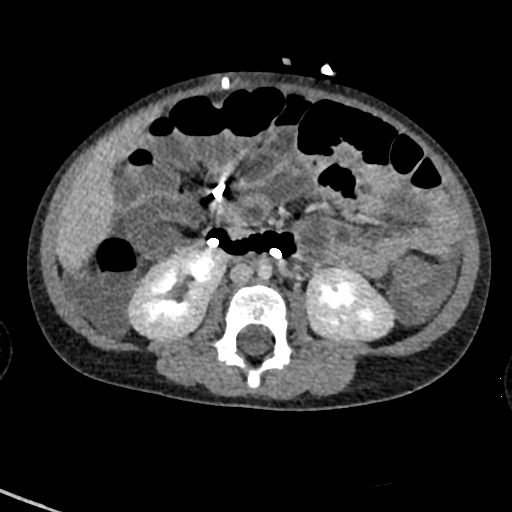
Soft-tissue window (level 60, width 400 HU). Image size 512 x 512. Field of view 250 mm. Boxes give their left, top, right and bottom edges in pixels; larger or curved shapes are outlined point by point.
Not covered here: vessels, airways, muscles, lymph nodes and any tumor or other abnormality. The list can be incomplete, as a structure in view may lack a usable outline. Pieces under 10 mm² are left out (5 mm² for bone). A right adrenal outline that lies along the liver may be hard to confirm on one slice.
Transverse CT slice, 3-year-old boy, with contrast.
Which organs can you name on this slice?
Liver, large intestine, gallbladder, right kidney, duodenum, small intestine and left kidney.
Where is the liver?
Outline (149, 114) (152, 115) (143, 126) (139, 140) (122, 159) (109, 167) (107, 189) (111, 217) (89, 252) (81, 277) (74, 279) (68, 273) (58, 248) (60, 219) (70, 190) (84, 167) (105, 142) (132, 122).
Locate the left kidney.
Outline (334, 267) (356, 272) (385, 301) (393, 317) (391, 327) (385, 334) (366, 340) (344, 340) (324, 336) (313, 328) (306, 305) (308, 284) (319, 271).
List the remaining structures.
Large intestine: outline (265, 84) (302, 94) (306, 99) (284, 109) (256, 145) (245, 151) (235, 151) (225, 165) (208, 167) (201, 164) (196, 171) (185, 171) (180, 175) (183, 188) (204, 207) (205, 219) (195, 227) (180, 228) (189, 240) (186, 246) (145, 265) (127, 300) (127, 331) (113, 336) (97, 328) (69, 301) (62, 277) (65, 273) (72, 280) (80, 281) (85, 274) (86, 262) (110, 225) (113, 214) (117, 210) (129, 210) (141, 200) (142, 184) (126, 163) (126, 158) (140, 141) (147, 124) (185, 96) (206, 94) (217, 100) (231, 90); outline (407, 254) (416, 255) (434, 263) (447, 260) (457, 263) (455, 279) (442, 304) (429, 320) (415, 326) (400, 321) (390, 304) (392, 265) (400, 256)
Gallbladder: left=109, top=164, right=141, bottom=209
Right kidney: outline (191, 248) (212, 250) (225, 260) (225, 269) (202, 319) (188, 334) (174, 339) (155, 339) (140, 333) (128, 316) (134, 290) (158, 263)
Duodenum: outline (214, 224) (224, 226) (238, 235) (264, 228) (292, 229) (299, 243) (301, 255) (299, 270) (294, 274) (284, 275) (271, 260) (264, 257) (231, 259) (218, 251) (204, 247) (201, 244) (202, 232)
Small intestine: outline (314, 97) (344, 101) (373, 112) (421, 145) (439, 170) (459, 219) (460, 243) (456, 256) (437, 258) (406, 249) (392, 260) (381, 277) (337, 264) (305, 267) (294, 221) (329, 205) (327, 201) (316, 198) (303, 197) (281, 203) (258, 226) (233, 226) (210, 221) (201, 194) (208, 172) (227, 166) (237, 153) (257, 147) (281, 114)
Bones: outline (253, 286) (265, 286) (276, 292) (282, 299) (286, 321) (285, 340) (290, 351) (289, 359) (282, 367) (262, 370) (259, 374) (259, 381) (254, 387) (248, 383) (248, 376) (251, 371) (259, 370) (264, 362) (274, 354) (276, 339) (272, 331) (261, 323) (249, 323) (237, 333) (235, 351) (243, 362) (240, 366) (222, 361) (218, 357) (216, 347) (225, 333) (226, 317) (234, 295) (242, 288)
Skin surface: left=1, top=326, right=11, bottom=371; outline (230, 70) (305, 75) (358, 90) (410, 120) (457, 165) (469, 183) (485, 220) (491, 250) (491, 275) (485, 308) (469, 346) (439, 378) (416, 391) (367, 405) (321, 411) (272, 411) (193, 403) (111, 385) (77, 371) (52, 348) (34, 313) (26, 275) (30, 230) (52, 177) (66, 157) (93, 130) (131, 102) (181, 80)